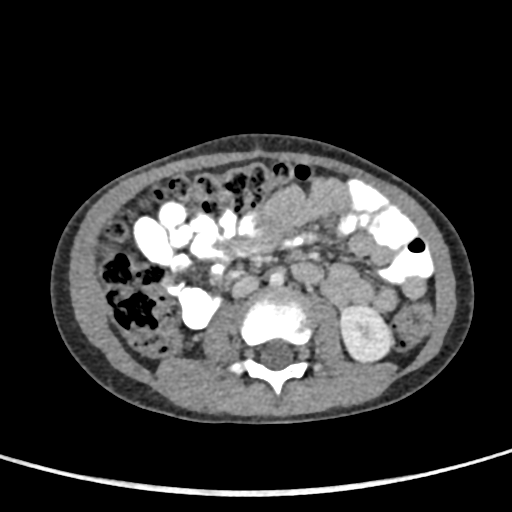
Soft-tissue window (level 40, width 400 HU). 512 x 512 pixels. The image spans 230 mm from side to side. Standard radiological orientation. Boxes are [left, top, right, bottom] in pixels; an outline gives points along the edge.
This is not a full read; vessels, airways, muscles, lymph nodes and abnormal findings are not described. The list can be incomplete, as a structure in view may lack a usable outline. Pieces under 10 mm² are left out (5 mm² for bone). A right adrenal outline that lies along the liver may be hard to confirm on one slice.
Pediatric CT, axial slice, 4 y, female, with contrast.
On this slice:
[{"structure": "small intestine", "location": ["outline 321,174 364,180 388,197 413,222 427,241 434,263 433,279 425,296 404,302 385,316 373,305 359,301 346,303 339,311 312,284 295,280 289,265 295,261 309,261 327,268 341,259 354,265 376,287 381,286 382,280 348,248 332,243 311,243 242,257 230,263 223,275 221,303 207,325 201,329 187,326 181,303 165,287 169,270 139,252 134,244 132,225 170,199 181,202 190,216 204,214 218,219 226,209 242,218 258,210 285,184 310,184"]},
{"structure": "large intestine", "location": ["outline 276,160 306,162 313,168 313,176 308,182 293,180 283,183 258,207 242,215 226,207 218,216 191,213 184,202 167,197 148,213 140,214 131,224 130,245 148,263 167,271 163,289 180,306 184,342 182,353 162,358 146,357 134,351 113,324 103,300 104,286 98,268 101,260 99,245 105,225 170,176 192,179 199,173 221,175 229,168 256,162 267,167", "[391, 301, 433, 352]"]},
{"structure": "left kidney", "location": ["[339, 304, 391, 363]"]},
{"structure": "bones", "location": ["outline 248,360 260,364 272,371 279,371 292,364 302,362 306,366 303,373 299,377 290,377 285,380 278,392 268,381 264,379 259,377 253,377 246,371 241,374 237,374 232,370 232,367 234,365 243,363", "[242, 301, 309, 345]"]},
{"structure": "skin surface", "location": ["outline 250,133 304,137 357,154 418,190 455,229 465,249 473,280 471,320 451,360 412,394 379,409 322,421 277,425 202,423 149,411 119,398 92,378 69,351 54,318 50,280 56,247 74,213 101,187 139,166 202,142"]}]